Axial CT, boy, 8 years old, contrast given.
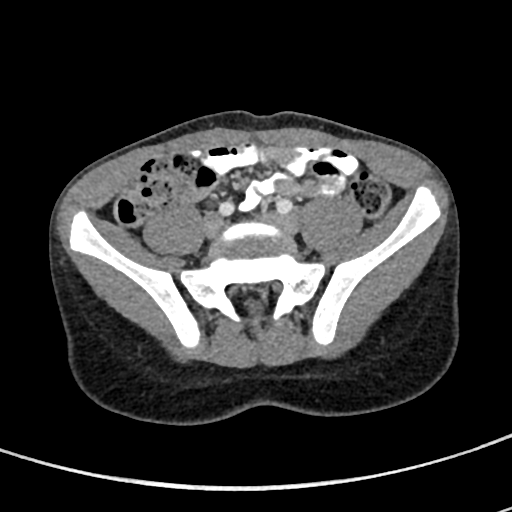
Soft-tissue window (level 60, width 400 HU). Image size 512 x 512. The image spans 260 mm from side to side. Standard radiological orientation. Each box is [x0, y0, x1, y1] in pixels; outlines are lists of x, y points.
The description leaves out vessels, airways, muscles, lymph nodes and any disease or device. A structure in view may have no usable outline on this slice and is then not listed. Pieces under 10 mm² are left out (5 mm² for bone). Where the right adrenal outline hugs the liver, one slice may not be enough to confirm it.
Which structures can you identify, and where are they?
The small bowel is at outline 248,142 274,146 335,147 354,156 359,166 349,178 346,191 340,195 271,194 254,209 241,212 239,205 249,184 254,180 268,179 279,168 272,161 258,161 230,169 226,174 227,182 215,186 200,201 181,203 196,172 204,165 202,159 189,152 191,150; area 18.6 cm². Large bowel at outline 176,151 189,154 202,163 195,171 185,193 173,206 158,211 143,225 135,228 120,226 113,211 113,204 118,195 146,161; [348, 170, 391, 220]; area 14.4 cm². The bone is at outline 81,211 85,213 96,231 124,257 147,268 167,272 171,276 197,325 199,338 194,346 188,347 180,341 163,310 138,283 107,262 71,248 71,224 73,217; outline 283,254 291,256 301,264 321,264 324,271 311,297 302,304 294,305 276,319 274,313 283,290 283,283 279,279 232,282 224,287 224,293 238,321 217,307 201,304 181,280 183,271 208,268 219,258 252,260; [223, 223, 278, 240]; outline 422,186 434,197 439,208 439,216 361,278 344,302 332,340 326,344 319,343 314,337 313,319 336,267 362,256 381,244 398,226 417,189. Body surface (skin) at outline 230,110 254,113 292,111 324,117 402,142 424,154 440,169 451,188 459,221 460,330 450,366 427,391 395,407 360,415 312,416 274,407 259,407 213,423 174,426 116,414 93,402 78,386 68,363 49,267 49,222 58,196 79,171 99,158 181,122.